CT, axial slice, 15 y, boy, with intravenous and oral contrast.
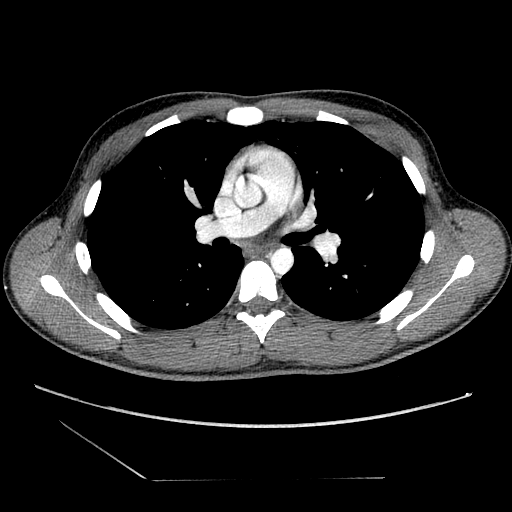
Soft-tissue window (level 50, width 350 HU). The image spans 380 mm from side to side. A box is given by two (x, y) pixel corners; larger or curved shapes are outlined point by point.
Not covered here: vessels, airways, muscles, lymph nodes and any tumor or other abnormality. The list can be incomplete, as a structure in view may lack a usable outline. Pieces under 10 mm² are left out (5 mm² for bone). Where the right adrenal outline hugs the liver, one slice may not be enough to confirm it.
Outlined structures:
Spinal canal: outline (258, 296) (264, 298) (268, 303) (268, 308) (266, 311) (260, 314) (252, 312) (248, 306) (249, 302) (253, 298). Right lung at outline (192, 120) (213, 124) (224, 122) (244, 128) (262, 124) (257, 136) (240, 147) (227, 162) (211, 209) (193, 222) (198, 243) (210, 246) (217, 238) (225, 238) (240, 250) (243, 264) (228, 299) (211, 316) (186, 327) (154, 327) (127, 313) (110, 296) (94, 270) (88, 248) (90, 220) (106, 179) (145, 138) (163, 128) with a hole (184, 177) (196, 186) (196, 194) (205, 206) (202, 211) (193, 207) (185, 197). Left lung at outline (267, 122) (342, 124) (386, 151) (403, 167) (419, 197) (423, 213) (419, 258) (403, 286) (378, 309) (355, 319) (331, 319) (299, 305) (286, 292) (282, 277) (292, 269) (294, 253) (292, 246) (283, 240) (293, 232) (309, 232) (314, 228) (318, 224) (318, 210) (314, 187) (311, 186) (307, 193) (305, 191) (294, 158) (264, 138) with a hole (372, 187) (374, 194) (365, 202) (364, 199) with a hole (326, 228) (337, 232) (342, 243) (338, 249) (338, 262) (325, 268) (312, 248) (300, 244). The heart is at outline (253, 144) (272, 146) (292, 159) (301, 180) (303, 210) (293, 225) (282, 224) (267, 232) (232, 237) (225, 232) (213, 206) (228, 164) (242, 148). Esophagus: outline (258, 244) (266, 244) (270, 246) (270, 253) (267, 258) (252, 253) (252, 249) (254, 246). Bones at outline (43, 275) (50, 275) (54, 277) (65, 294) (85, 316) (97, 322) (100, 325) (115, 330) (120, 336) (118, 338) (115, 338) (92, 325) (65, 298) (47, 292) (40, 281) (40, 278); outline (79, 243) (85, 245) (89, 254) (90, 264) (85, 272) (81, 269) (75, 253) (75, 247); outline (97, 181) (99, 181) (100, 183) (99, 193) (93, 209) (86, 215) (84, 213) (85, 200) (91, 187); outline (98, 294) (103, 294) (109, 298) (127, 315) (129, 324) (133, 328) (133, 331) (121, 326) (103, 309) (97, 299); outline (174, 115) (178, 119) (177, 122) (161, 127) (148, 135) (146, 134) (146, 132) (152, 126); outline (243, 107) (257, 108) (260, 110) (262, 114) (261, 119) (251, 124) (240, 124) (228, 120) (228, 113) (231, 110) (234, 108); outline (276, 310) (280, 310) (284, 314) (271, 325) (266, 332) (264, 340) (262, 342) (260, 341) (257, 334) (243, 320) (240, 320) (236, 317) (241, 312) (245, 312) (253, 317) (255, 317) (258, 314) (261, 314) (265, 317); outline (252, 261) (262, 261) (272, 271) (275, 277) (275, 290) (277, 294) (276, 299) (269, 300) (261, 295) (258, 291) (252, 298) (245, 302) (239, 299) (240, 279) (242, 272) (244, 268); outline (320, 111) (337, 116) (345, 120) (346, 123) (318, 119) (317, 118); outline (405, 291) (411, 292) (410, 300) (406, 306) (390, 320) (378, 323) (382, 316) (382, 309); outline (465, 255) (471, 256) (474, 261) (472, 270) (466, 276) (456, 278) (425, 310) (403, 327) (398, 329) (397, 327) (399, 323) (406, 316) (419, 310) (442, 289) (452, 276) (460, 259); outline (404, 158) (407, 158) (417, 168) (424, 183) (425, 190) (423, 192) (418, 191) (406, 171) (403, 164); outline (429, 231) (432, 232) (434, 236) (434, 248) (428, 261) (425, 261) (421, 256) (420, 251) (422, 248) (424, 236). The skin surface is at outline (326, 89) (367, 94) (410, 116) (429, 137) (452, 186) (491, 212) (510, 233) (510, 276) (488, 305) (459, 330) (410, 355) (362, 371) (329, 375) (295, 373) (219, 381) (169, 381) (133, 375) (72, 355) (41, 337) (15, 312) (1, 286) (2, 262) (21, 230) (61, 192) (86, 142) (111, 116) (138, 102) (174, 92) (255, 96).